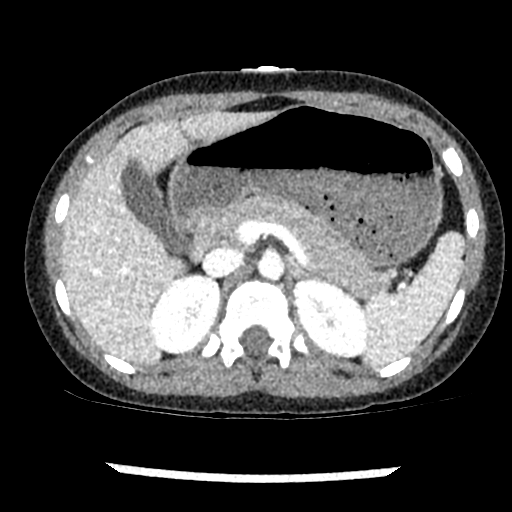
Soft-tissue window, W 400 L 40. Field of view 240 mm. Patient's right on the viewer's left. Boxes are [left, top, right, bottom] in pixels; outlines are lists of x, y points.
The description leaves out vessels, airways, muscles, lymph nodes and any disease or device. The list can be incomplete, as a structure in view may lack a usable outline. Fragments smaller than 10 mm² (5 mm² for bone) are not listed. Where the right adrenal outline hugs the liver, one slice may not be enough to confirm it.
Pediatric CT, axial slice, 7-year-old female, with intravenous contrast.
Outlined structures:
- Spinal canal: [245, 329, 267, 353]
- Liver: outline 240,111 261,111 268,115 191,145 155,174 134,154 127,155 121,162 119,194 124,209 171,256 184,258 188,268 162,289 151,308 148,334 161,357 152,364 143,364 106,350 94,341 78,317 64,269 66,226 84,180 115,142 142,124 213,112
- Gallbladder: outline 129,156 140,159 151,174 164,208 177,224 179,230 191,240 192,250 190,253 170,252 124,206 120,180 122,165
- Spleen: outline 448,230 463,235 465,249 457,285 439,320 429,334 407,353 380,366 365,365 361,359 368,336 364,305 381,294 394,294 406,288 428,259 438,237
- Stomach: outline 295,104 312,104 374,116 415,130 426,138 435,158 442,206 435,229 421,249 397,263 372,265 295,206 258,189 248,192 226,211 204,209 189,228 180,226 167,193 178,159 196,145 265,120
- Pancreas: outline 255,195 266,195 284,202 326,229 367,265 385,273 389,279 386,289 369,299 361,299 318,276 312,271 296,236 282,224 245,219 232,225 228,212
- Duodenum: outline 205,211 217,213 225,229 214,243 204,251 200,260 197,263 193,263 190,260 190,257 194,249 194,236 192,233 192,229 197,219
- Right kidney: outline 190,275 206,276 217,283 220,292 217,314 208,332 195,346 182,352 167,352 157,346 152,336 151,320 154,308 162,293 174,281
- Left kidney: outline 304,280 318,280 335,286 359,305 363,313 365,330 363,349 360,354 354,356 334,354 319,346 308,334 300,321 294,294 295,285
- Bones: [55, 194, 69, 222]; [55, 280, 70, 314]; [86, 156, 92, 162]; [104, 354, 134, 373]; outline 253,281 278,287 287,301 287,316 294,330 289,341 290,358 286,367 282,367 280,360 268,352 274,338 261,324 252,324 241,332 237,340 243,353 229,366 224,363 221,356 223,347 221,340 212,355 202,355 210,335 215,334 219,338 221,336 219,326 226,316 228,300 232,293 246,282; [294, 334, 307, 352]; [379, 357, 410, 376]; [442, 148, 462, 176]; [446, 289, 464, 323]; [466, 209, 479, 237]
- Skin surface: outline 262,66 349,71 394,82 426,100 463,134 491,178 506,235 506,264 493,315 472,351 436,387 412,399 359,411 313,417 183,413 105,397 80,382 61,362 42,333 28,298 24,272 25,245 30,215 40,187 65,147 90,123 131,93 182,74